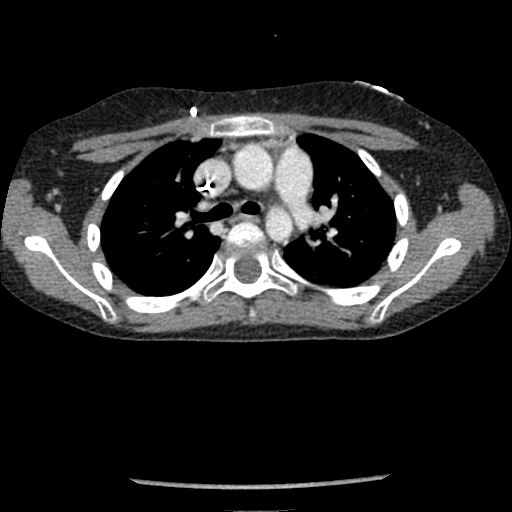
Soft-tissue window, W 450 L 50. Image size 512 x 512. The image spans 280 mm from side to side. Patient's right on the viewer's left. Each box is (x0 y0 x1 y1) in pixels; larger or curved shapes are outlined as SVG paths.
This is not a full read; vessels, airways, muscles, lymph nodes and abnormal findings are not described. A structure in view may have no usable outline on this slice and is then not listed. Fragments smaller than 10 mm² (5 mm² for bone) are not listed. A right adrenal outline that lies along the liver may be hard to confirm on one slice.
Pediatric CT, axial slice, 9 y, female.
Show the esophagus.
At (228 214 260 223).
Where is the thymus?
At (259 138 287 146).
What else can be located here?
- Spinal canal: (234 258 259 282)
- Right lung: outline M203 140H217L219 144L191 172L190 179L198 198L185 208L177 209L169 229L154 241L175 235L178 231L179 238L189 241L194 237V229L203 226L210 236L218 238L219 244L207 268L187 287L172 293H143L130 286L108 262L102 246L104 215L120 183L151 154L175 142L199 144Z with a hole M186 163L182 171V182L186 187L182 188L173 179L177 169Z
- Left lung: outline M308 135L324 138L354 154L393 205L395 220L389 249L373 271L364 273L356 261L353 267L358 278L353 281L340 282L330 278L329 267L326 277L303 275L284 255L289 244L301 239L312 252H317L327 243L345 254L348 262L352 257H365L335 239L339 233L333 221L340 203L338 190L332 191L322 203H314V160L299 143Z
- Bones: outline M33 235L40 236L47 242L51 252L58 263L82 287L103 298L109 304L112 305L115 309V316L110 322L104 320L105 318L102 315L96 301L76 287L61 272L55 262L49 256L43 252L31 250L26 246L24 240L27 237Z; (87 224 99 251); (92 262 111 289); (102 171 123 199); outline M259 254H264L267 257L269 268L272 271L297 285L295 293L288 294L281 289L272 287L246 297L231 290H224L219 293L217 298L208 300L204 296L205 285L194 299L185 296L178 300L176 305L163 312H138L131 308L126 301L129 297L135 296H173L187 290L206 273L215 256L221 262V270L215 279L225 273L226 261L233 257L235 259L233 263L235 278L243 284L253 283L262 271L257 257Z; (206 116 273 137); (228 223 262 244); outline M275 251H277L280 258L287 266L306 283L286 275L274 267L272 263V258Z; (326 285 379 305); (358 150 380 175); outline M446 238H454L458 240L460 243L459 249L450 255L441 256L432 262L415 283L391 299L385 310V318L379 322L376 321L372 315L375 309V305L379 301L384 300L390 294L414 278L424 268L435 253L440 243Z; outline M404 238L407 240V249L401 263L393 271L389 265L388 257L393 247L401 239Z; (394 194 408 225)
- Skin surface: outline M316 81L366 82L385 88L455 130L478 152L510 214L511 244L510 255L477 294L417 327L378 339L138 341L104 337L70 326L33 309L1 285V210L27 142L44 125L131 88L228 91Z